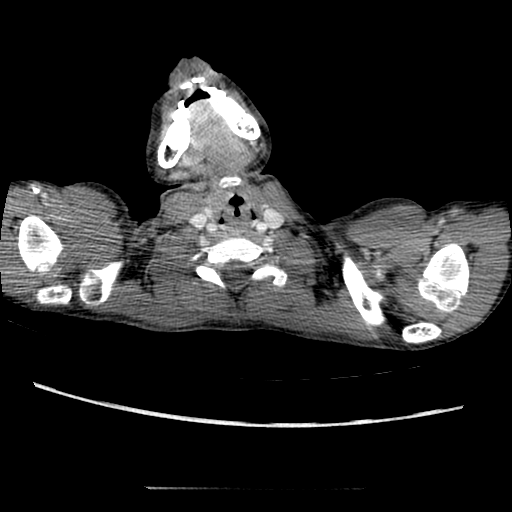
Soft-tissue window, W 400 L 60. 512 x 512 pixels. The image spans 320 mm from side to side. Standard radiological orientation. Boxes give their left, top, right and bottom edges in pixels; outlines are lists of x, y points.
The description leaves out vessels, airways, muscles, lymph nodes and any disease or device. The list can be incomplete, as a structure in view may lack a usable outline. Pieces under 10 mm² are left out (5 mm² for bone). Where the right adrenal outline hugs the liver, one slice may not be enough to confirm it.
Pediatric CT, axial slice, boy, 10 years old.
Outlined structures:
The vertebral canal is at outline (228, 261) (243, 261) (249, 267) (251, 272) (242, 283) (232, 285) (223, 278) (221, 274) (221, 269) (223, 265). Bone: outline (31, 215) (38, 217) (48, 226) (57, 236) (61, 244) (62, 248) (57, 255) (56, 260) (52, 264) (49, 264) (45, 271) (39, 271) (37, 267) (31, 270) (22, 258) (18, 247) (21, 223) (25, 218); outline (56, 286) (64, 286) (71, 292) (67, 302) (40, 301) (38, 298) (38, 293) (41, 289); outline (111, 263) (119, 263) (120, 265) (111, 284) (111, 289) (107, 297) (103, 301) (100, 301) (102, 297) (102, 281) (99, 278) (97, 278) (94, 282) (85, 286) (85, 299) (82, 299) (80, 296) (80, 285) (84, 281) (86, 275) (92, 270) (100, 270); outline (180, 100) (183, 100) (184, 107) (189, 111) (187, 117) (187, 121) (190, 125) (189, 142) (186, 149) (176, 163) (169, 168) (164, 168) (158, 163) (158, 148) (165, 135) (166, 129) (174, 121) (171, 115) (177, 109) (177, 103); left=180, top=81, right=191, bottom=88; left=192, top=77, right=203, bottom=82; left=194, top=255, right=198, bottom=258; outline (199, 266) (205, 266) (214, 270) (218, 275) (223, 286) (203, 279) (196, 271) (196, 269); outline (230, 238) (244, 238) (264, 249) (260, 252) (257, 257) (250, 261) (244, 261) (239, 258) (231, 257) (223, 262) (211, 263) (208, 260) (208, 253) (203, 249) (207, 247) (212, 247); outline (208, 86) (213, 86) (219, 90) (224, 91) (227, 97) (230, 97) (234, 100) (246, 113) (253, 117) (260, 131) (258, 137) (254, 140) (249, 140) (236, 135) (229, 129) (226, 121) (215, 110) (208, 100) (211, 95) (204, 90) (204, 88); left=220, top=177, right=240, bottom=187; outline (266, 265) (273, 266) (282, 271) (286, 276) (285, 282) (281, 285) (275, 284) (273, 282) (275, 276) (271, 274) (258, 279) (252, 276) (257, 269); left=267, top=248, right=271, bottom=251; outline (346, 258) (349, 258) (356, 266) (361, 273) (366, 285) (372, 291) (378, 293) (381, 296) (378, 302) (378, 306) (383, 319) (380, 323) (372, 324) (366, 322) (355, 306) (344, 280) (343, 268); outline (420, 323) (433, 324) (440, 330) (439, 334) (431, 339) (423, 341) (414, 342) (405, 340) (402, 334) (403, 330) (409, 326); outline (450, 244) (456, 244) (461, 248) (467, 262) (469, 274) (466, 291) (459, 298) (460, 303) (458, 307) (447, 311) (440, 309) (433, 301) (423, 297) (420, 294) (418, 284) (420, 280) (426, 280) (423, 274) (431, 258) (436, 252). The body surface (skin) is at outline (187, 58) (204, 61) (246, 94) (269, 130) (269, 171) (299, 206) (320, 220) (333, 220) (368, 202) (389, 197) (410, 200) (426, 208) (458, 200) (491, 199) (500, 202) (510, 214) (511, 271) (510, 288) (496, 307) (474, 329) (452, 341) (428, 349) (399, 351) (317, 341) (263, 329) (156, 332) (35, 311) (9, 300) (1, 292) (0, 229) (1, 213) (13, 185) (23, 180) (55, 184) (95, 182) (114, 191) (136, 218) (150, 216) (157, 208) (161, 194) (148, 171) (145, 156) (151, 112) (174, 68).